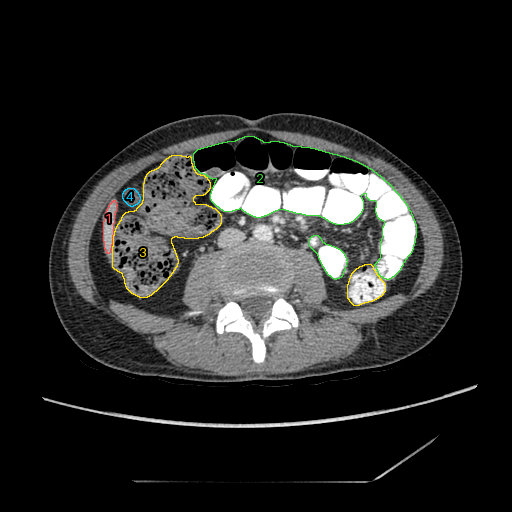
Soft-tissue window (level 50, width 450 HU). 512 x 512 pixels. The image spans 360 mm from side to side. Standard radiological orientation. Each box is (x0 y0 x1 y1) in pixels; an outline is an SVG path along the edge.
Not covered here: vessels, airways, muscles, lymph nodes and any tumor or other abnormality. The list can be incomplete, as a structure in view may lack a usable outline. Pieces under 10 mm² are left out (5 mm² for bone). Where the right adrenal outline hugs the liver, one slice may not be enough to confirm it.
Pediatric CT, axial slice, 14-year-old male, IV and oral contrast given.
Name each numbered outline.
1: liver
2: small intestine
3: large intestine
4: gallbladder
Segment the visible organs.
| Structure | Location |
|---|---|
| Liver | outline M113 200H115L117 205L114 215L111 249L110 252L107 253L104 248L103 241V221L105 212L109 204Z |
| Large intestine | outline M171 155L190 156L195 171L207 177L209 190L203 195H196L193 200L196 204L215 208L221 215V223L203 237H173L171 242L178 259L177 266L156 291L147 297H139L126 288L122 274L112 267L113 235L122 215L135 210L142 202L146 174Z; outline M364 264H371L373 266L376 273L385 284V291L381 296L372 301L365 302L359 305H353L347 298V284L351 273L356 268Z |
| Gallbladder | outline M127 188H134L140 196L139 202L133 206L128 205L122 198V193Z |
| Small intestine | outline M244 136L344 156L380 175L407 204L416 224L413 249L400 270L389 279L378 274L374 264L380 257L384 222L376 215V202L369 200L365 193L361 196V213L344 224L284 209L255 217L240 208L223 211L216 206L210 199L216 179L195 168L193 153L197 149Z; outline M313 235H318L323 242L340 249L344 253L347 262L341 277L334 279L327 274L317 254L309 246V239Z |
| Bones | outline M229 302H234L239 306L242 311L243 317L250 323L253 332L258 334L263 340L265 346V355L262 361L257 362L254 360L252 355V343L250 339L241 332L226 331L224 329L222 333H218L216 324L218 314L220 310Z; outline M280 298L291 306L297 316L298 324L296 327L292 326L288 329L273 331L265 337L263 335L264 324L271 315V310L274 303Z; (264 286 276 291) |
| Skin surface | outline M210 114L250 119L272 114H307L338 122L386 148L433 189L457 232L461 250V281L447 321L426 346L400 361L371 369L303 379L216 382L120 371L97 362L74 342L56 312L48 275L50 249L64 211L84 183L135 140L171 122Z |